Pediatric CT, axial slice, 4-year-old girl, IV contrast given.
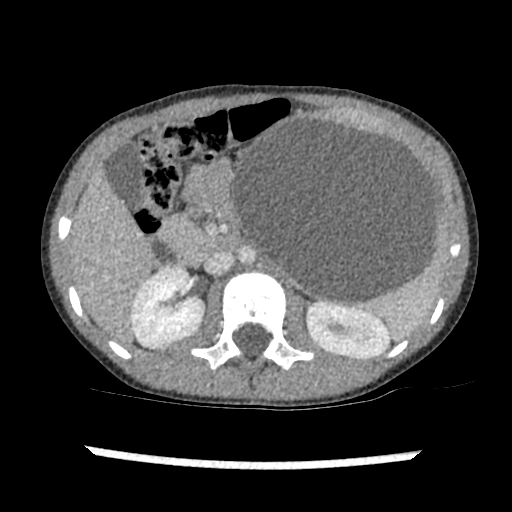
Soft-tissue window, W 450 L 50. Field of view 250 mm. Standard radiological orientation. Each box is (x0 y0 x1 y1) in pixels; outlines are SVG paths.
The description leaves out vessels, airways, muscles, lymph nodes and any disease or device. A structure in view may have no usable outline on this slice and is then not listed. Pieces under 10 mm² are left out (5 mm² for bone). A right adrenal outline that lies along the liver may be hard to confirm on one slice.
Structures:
[{"structure": "liver", "location": ["outline M98 164L110 188L143 236L151 266L150 273L135 289L129 306L132 343L113 338L95 323L78 294L72 274L71 229L82 196Z"]},
{"structure": "gallbladder", "location": ["(106 141 141 201)"]},
{"structure": "large intestine", "location": ["outline M275 96L291 99L293 113L245 144L211 161H188L182 168L175 210L164 222L162 231L145 237L124 203L136 200L143 189L136 137L165 122Z"]},
{"structure": "right kidney", "location": ["outline M168 267L183 268L191 276L170 302L174 304L186 296L196 295L203 301L205 313L193 335L178 340L165 351H153L143 347L136 339L131 325V307L134 296L143 283L159 270Z"]},
{"structure": "duodenum", "location": ["(148 234 178 267)"]},
{"structure": "pancreas", "location": ["(164 213 210 254)"]},
{"structure": "small intestine", "location": ["outline M225 155L231 159L232 163L229 181V201L235 218L234 223L211 220L194 215L184 207L182 199V191L189 166L212 162Z"]},
{"structure": "spleen", "location": ["outline M334 105L367 110L404 129L431 154L445 184L449 237L441 286L425 319L399 341L393 338L387 322L375 312L344 302L315 298L280 273L251 244L232 205L231 183L236 168L260 136L299 114Z"]},
{"structure": "spinal canal", "location": ["(233 321 269 354)"]},
{"structure": "left kidney", "location": ["outline M315 302L342 304L375 315L385 324L389 334L390 341L387 349L380 355L368 359L346 357L321 349L311 339L306 323L308 308Z"]},
{"structure": "bones", "location": ["(58 216 71 239)", "(69 287 82 316)", "(109 341 130 358)", "outline M252 272L265 274L280 285L285 298L281 327L283 337L295 350L311 352V359L295 360L285 369L266 357L264 352L273 339V334L261 323L252 321L239 324L231 333L240 353L214 369L205 358L195 356L191 352L194 348H210L219 341L220 337L217 335L223 331V298L227 286L239 276Z", "(388 341 407 356)", "(430 299 443 323)", "(450 244 459 255)"]},
{"structure": "skin surface", "location": ["outline M230 84L326 86L395 103L432 126L451 147L461 165L471 191L478 229L477 268L469 299L451 331L429 354L374 391L331 405L300 410L209 407L152 395L130 387L108 371L71 333L52 303L41 264L42 226L56 181L79 145L103 123L126 110L177 92Z"]}]